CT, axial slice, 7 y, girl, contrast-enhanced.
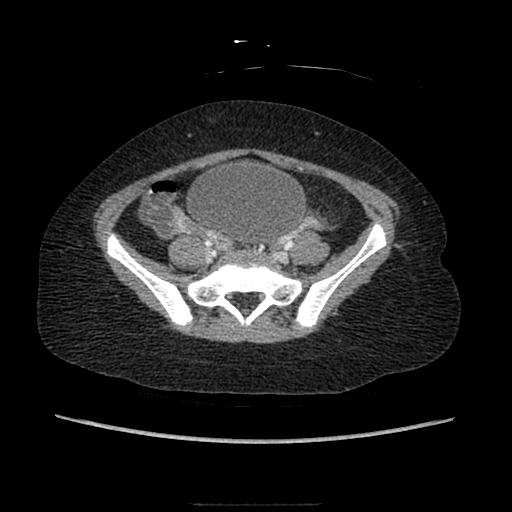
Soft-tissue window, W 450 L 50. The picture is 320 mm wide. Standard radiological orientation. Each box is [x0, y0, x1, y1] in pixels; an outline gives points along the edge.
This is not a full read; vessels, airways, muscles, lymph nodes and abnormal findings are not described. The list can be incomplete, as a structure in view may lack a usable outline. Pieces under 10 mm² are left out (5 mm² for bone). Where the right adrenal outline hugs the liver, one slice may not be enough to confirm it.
On this slice:
Small intestine: [148, 179, 196, 235]; 7.1 cm²
Large intestine: outline 207,229 214,230 231,238 234,242 233,246 226,250 218,249 215,244 206,236 205,232; 1.5 cm²
Urinary bladder: outline 238,161 266,164 287,173 299,183 305,196 305,210 291,231 268,241 249,241 201,223 190,214 187,196 193,182 216,166; 29.0 cm²
Bones: outline 112,235 123,249 142,267 160,279 175,286 183,301 189,308 191,319 188,322 182,325 173,321 149,287 128,267 107,252 107,242 109,237; outline 229,264 245,269 264,266 284,277 297,280 301,284 301,290 289,303 271,304 248,325 245,323 242,325 223,306 199,304 188,293 188,286 191,283 199,281 with a hole 236,290 261,291 265,294 265,299 245,320 224,298 226,293; outline 375,224 378,224 384,233 385,245 360,262 336,286 320,310 315,323 311,326 303,326 297,320 298,310 311,286 316,282 332,276 346,266 362,248
Skin surface: outline 224,100 290,104 332,118 376,140 426,188 443,218 446,231 443,262 455,283 460,301 457,332 438,358 417,369 387,375 344,393 242,395 150,389 67,363 46,347 36,316 38,259 44,232 60,204 104,159 140,132 184,110